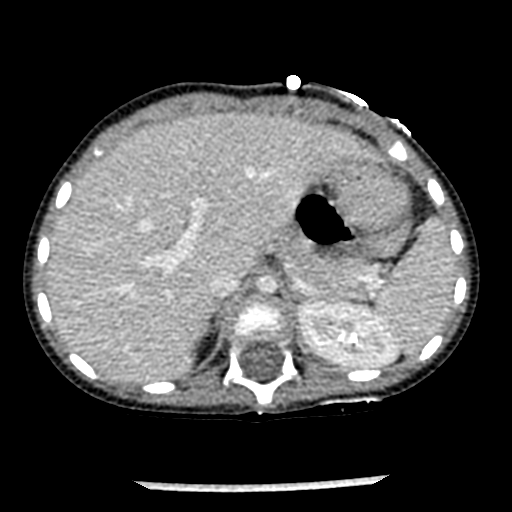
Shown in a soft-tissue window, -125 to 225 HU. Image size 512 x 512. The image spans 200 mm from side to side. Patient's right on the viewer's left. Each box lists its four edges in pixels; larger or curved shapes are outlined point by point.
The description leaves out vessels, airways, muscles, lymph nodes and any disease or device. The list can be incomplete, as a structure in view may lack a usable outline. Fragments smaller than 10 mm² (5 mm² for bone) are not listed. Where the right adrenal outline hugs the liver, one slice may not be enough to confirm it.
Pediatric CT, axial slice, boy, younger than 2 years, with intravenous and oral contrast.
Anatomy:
Liver: outline (211, 112) (257, 113) (331, 124) (368, 142) (381, 159) (349, 155) (331, 159) (301, 193) (283, 224) (261, 247) (248, 272) (240, 276) (231, 270) (223, 270) (211, 279) (209, 291) (219, 304) (211, 316) (195, 319) (187, 325) (194, 357) (181, 376) (138, 383) (112, 379) (79, 356) (56, 327) (45, 289) (52, 230) (81, 178) (124, 136) (158, 122); area 76.5 cm²
Right kidney: left=188, top=320, right=210, bottom=343
Right adrenal: left=210, top=310, right=220, bottom=338
Vertebral canal: outline (257, 342) (269, 342) (275, 345) (281, 351) (284, 358) (281, 369) (276, 374) (267, 379) (258, 379) (251, 377) (245, 374) (238, 365) (238, 358) (242, 350)
Pancreas: outline (283, 228) (288, 229) (312, 252) (324, 260) (334, 263) (365, 262) (364, 281) (367, 299) (354, 301) (330, 299) (318, 293) (291, 271) (270, 245) (270, 241); area 5.3 cm²
Small bowel: outline (315, 187) (321, 188) (350, 222) (364, 230) (397, 228) (410, 215) (415, 214) (415, 221) (401, 252) (393, 259) (373, 262) (359, 259) (330, 261) (314, 252) (286, 222) (301, 196); area 7.8 cm²
Left kidney: outline (306, 299) (356, 303) (376, 309) (395, 330) (400, 343) (399, 355) (391, 363) (372, 369) (347, 369) (318, 357) (304, 342) (298, 323) (297, 309); area 8.7 cm²
Stomach: outline (340, 157) (379, 162) (401, 175) (409, 189) (412, 208) (399, 225) (382, 229) (364, 228) (346, 216) (318, 181) (326, 166); area 7.5 cm²
Spleen: outline (435, 214) (445, 224) (457, 261) (453, 301) (439, 331) (409, 362) (395, 326) (374, 304) (389, 275) (416, 241) (422, 224); area 10.6 cm²
Bone: left=37, top=237, right=49, bottom=263; left=37, top=293, right=51, bottom=322; left=56, top=182, right=71, bottom=207; left=70, top=353, right=96, bottom=378; left=144, top=381, right=173, bottom=393; outline (232, 352) (235, 354) (238, 365) (242, 372) (241, 376) (247, 380) (251, 380) (258, 384) (269, 384) (283, 374) (282, 368) (286, 358) (286, 352) (288, 352) (291, 356) (291, 362) (296, 373) (292, 375) (289, 379) (286, 379) (280, 383) (273, 390) (271, 400) (269, 402) (260, 403) (255, 393) (247, 386) (235, 382) (232, 378) (228, 380) (227, 384) (224, 383) (226, 374) (230, 368); outline (254, 302) (266, 304) (278, 310) (281, 318) (279, 318) (277, 322) (281, 326) (279, 329) (274, 330) (274, 335) (268, 329) (253, 330) (251, 332) (251, 335) (236, 334) (234, 326) (238, 321) (237, 319) (239, 315) (246, 307) (249, 307); left=348, top=370, right=379, bottom=381; left=389, top=142, right=406, bottom=160; left=419, top=335, right=441, bottom=360; left=428, top=179, right=444, bottom=204; left=450, top=230, right=463, bottom=253; left=454, top=277, right=466, bottom=303
Body surface (skin): outline (177, 82) (240, 85) (281, 82) (292, 90) (307, 82) (324, 84) (359, 106) (389, 118) (433, 159) (452, 184) (469, 219) (477, 247) (479, 288) (473, 315) (463, 336) (431, 374) (412, 387) (379, 400) (330, 403) (282, 413) (194, 415) (143, 411) (107, 403) (78, 388) (55, 367) (32, 330) (22, 287) (26, 243) (40, 202) (60, 167) (95, 124) (129, 100)